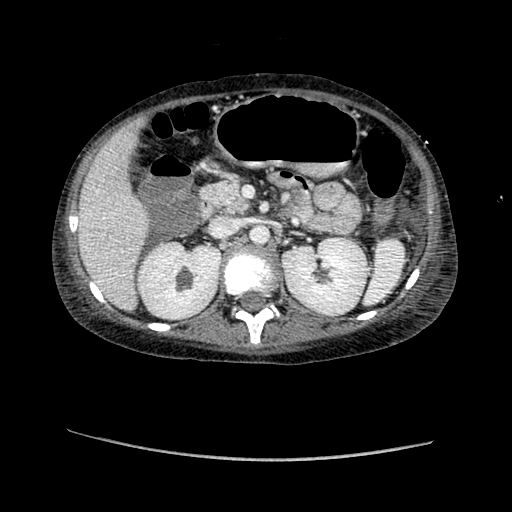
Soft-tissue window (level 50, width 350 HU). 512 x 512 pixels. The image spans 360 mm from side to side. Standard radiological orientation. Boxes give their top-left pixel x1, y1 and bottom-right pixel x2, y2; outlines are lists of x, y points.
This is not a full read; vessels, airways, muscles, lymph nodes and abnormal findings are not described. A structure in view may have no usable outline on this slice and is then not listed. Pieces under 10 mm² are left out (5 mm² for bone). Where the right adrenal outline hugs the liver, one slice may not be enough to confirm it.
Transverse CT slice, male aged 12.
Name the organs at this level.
Liver, right kidney, large bowel, pancreas, duodenum, stomach, vertebral canal, small bowel, left kidney and spleen.
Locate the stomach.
Outline [267, 93, 313, 96, 346, 106, 356, 117, 360, 132, 357, 152, 350, 165, 339, 174, 314, 178, 287, 167, 241, 167, 224, 160, 217, 153, 212, 136, 217, 116, 235, 103].
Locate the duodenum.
Outline [202, 199, 206, 200, 213, 206, 212, 214, 206, 221, 203, 221, 201, 217].
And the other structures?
- Liver: outline [143, 118, 145, 122, 131, 152, 127, 173, 132, 193, 145, 208, 149, 228, 134, 271, 138, 304, 133, 311, 125, 311, 103, 294, 84, 264, 78, 241, 79, 202, 84, 181, 102, 145, 127, 123]
- Right kidney: outline [167, 241, 179, 242, 187, 250, 199, 245, 214, 246, 221, 254, 214, 296, 199, 313, 180, 320, 152, 315, 143, 303, 137, 284, 137, 272, 146, 254]
- Large bowel: outline [163, 152, 175, 154, 193, 172, 198, 227, 186, 236, 167, 237, 156, 233, 151, 225, 148, 208, 138, 195, 138, 183, 143, 166]; outline [202, 100, 209, 106, 209, 122, 203, 129, 178, 134, 164, 140, 157, 139, 150, 134, 149, 121, 156, 112]; outline [376, 127, 390, 130, 403, 145, 407, 157, 405, 176, 395, 202, 395, 211, 386, 227, 380, 232, 373, 227, 373, 197, 366, 184, 360, 162, 362, 140, 370, 129]
- Pancreas: outline [233, 180, 235, 180, 238, 183, 241, 196, 250, 203, 249, 208, 245, 211, 224, 211, 219, 209, 208, 199, 200, 195, 200, 190, 205, 185, 216, 182]
- Vertebral canal: outline [250, 291, 260, 292, 264, 295, 264, 304, 258, 310, 248, 310, 241, 304, 240, 298, 242, 294]
- Small bowel: outline [279, 168, 297, 172, 315, 184, 329, 181, 341, 182, 348, 192, 359, 198, 361, 221, 348, 233, 322, 235, 303, 229, 297, 215, 280, 219, 279, 211, 288, 202, 291, 193, 265, 178, 266, 174]
- Left kidney: outline [328, 237, 346, 238, 356, 243, 365, 255, 368, 268, 365, 286, 357, 303, 348, 312, 335, 316, 314, 311, 292, 295, 286, 285, 281, 259, 286, 250, 298, 246, 315, 247]
- Spleen: outline [388, 239, 397, 240, 402, 244, 405, 254, 403, 266, 394, 284, 385, 296, 376, 303, 364, 305, 362, 302, 375, 266, 375, 246, 378, 242]
- Bone: x1=69 y1=216 x2=77 y2=230; x1=90 y1=283 x2=103 y2=301; x1=149 y1=323 x2=169 y2=331; outline [236, 255, 243, 255, 257, 260, 262, 265, 262, 271, 252, 271, 253, 274, 258, 278, 259, 285, 250, 286, 247, 289, 238, 293, 230, 293, 228, 292, 228, 286, 225, 282, 225, 270, 229, 261]; outline [272, 306, 276, 309, 278, 314, 274, 312, 273, 316, 264, 322, 259, 334, 259, 341, 257, 343, 253, 343, 250, 340, 250, 333, 246, 322, 236, 317, 236, 313, 241, 310, 254, 317, 264, 308, 268, 308, 270, 310]; x1=358 y1=311 x2=375 y2=319; x1=406 y1=270 x2=418 y2=288
- Body surface (skin): outline [260, 72, 308, 74, 359, 90, 391, 109, 425, 142, 445, 184, 457, 246, 455, 284, 439, 315, 415, 335, 389, 347, 297, 365, 159, 357, 122, 347, 83, 327, 64, 305, 52, 268, 56, 211, 68, 173, 82, 148, 117, 114, 158, 92, 187, 82]